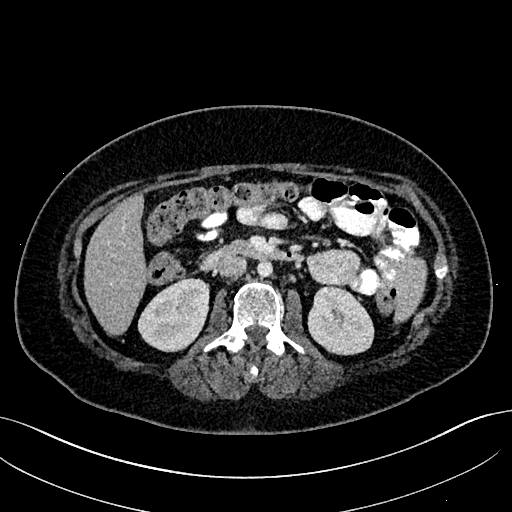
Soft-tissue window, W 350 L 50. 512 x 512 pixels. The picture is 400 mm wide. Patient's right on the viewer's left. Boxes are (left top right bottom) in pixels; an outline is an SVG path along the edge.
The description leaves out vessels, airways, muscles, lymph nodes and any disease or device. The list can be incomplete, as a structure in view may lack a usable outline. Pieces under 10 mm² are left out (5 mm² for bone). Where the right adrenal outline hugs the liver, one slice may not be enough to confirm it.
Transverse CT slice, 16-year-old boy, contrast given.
On this slice:
[{"structure": "liver", "location": ["outline M139 194L143 199L140 226L146 283L128 327L123 333L113 335L98 321L85 294L86 250L99 224L118 205Z"]},
{"structure": "right kidney", "location": ["outline M185 279H199L205 283L208 291L207 314L191 343L178 351H162L145 341L138 328V321L157 294Z"]},
{"structure": "large intestine", "location": ["outline M289 180L295 182L299 189L298 197L292 201L287 202L273 195L251 204H232L188 220L180 233L159 247L152 245L147 238L148 215L160 202L169 200L184 188L201 186L207 189L216 184L230 188L240 181L281 183Z", "(147 250 185 285)", "(375 282 398 317)"]},
{"structure": "small intestine", "location": ["outline M226 209L228 211V217L227 220L220 226L221 232L217 237L210 240H200L195 237L194 232L196 230L200 232L206 231L204 227L200 226V222L205 216L211 212Z", "(235 198 288 229)", "outline M322 176L348 184L363 182L377 188L390 206L406 208L416 217L419 244L407 259L398 283L391 280L372 295H364L348 285L321 284L312 278L307 263L310 255L331 249H348L355 252L365 266L373 267L372 257L381 248L370 235H352L339 228L329 213L313 221L299 208L297 202L308 195L300 190V186Z"]},
{"structure": "duodenum", "location": ["outline M226 245L250 246L266 253H271L276 249H281L297 253L299 254V256L292 260H261L242 254H232L222 258L205 271H202L198 267V263L204 257Z"]},
{"structure": "pancreas", "location": ["(232 240 247 245)"]},
{"structure": "spinal canal", "location": ["(249 325 264 340)"]},
{"structure": "left kidney", "location": ["outline M325 286L338 287L350 293L369 316L373 326V338L371 345L366 350L355 354L333 353L322 347L312 336L308 327V314L314 303V295L318 289Z"]},
{"structure": "spleen", "location": ["(393 256 427 323)"]},
{"structure": "bones", "location": ["outline M252 283L270 286L279 297L282 306L279 319L280 329L287 338L302 348V352L285 340L282 342L284 350L280 354L272 351L267 346L268 340L266 338L270 330L258 322L244 328L247 337L243 340L242 346L236 351L228 349L223 344L204 350L207 345L227 332L232 326L234 298L243 286Z", "(251 367 257 374)", "(436 267 447 277)"]},
{"structure": "skin surface", "location": ["outline M247 104L316 108L370 122L416 146L453 181L481 231L493 286L487 338L479 354L462 371L398 407L336 427L289 435H202L175 431L97 409L73 395L26 354L14 317L16 278L30 231L60 181L93 152L135 128L191 110Z"]}]